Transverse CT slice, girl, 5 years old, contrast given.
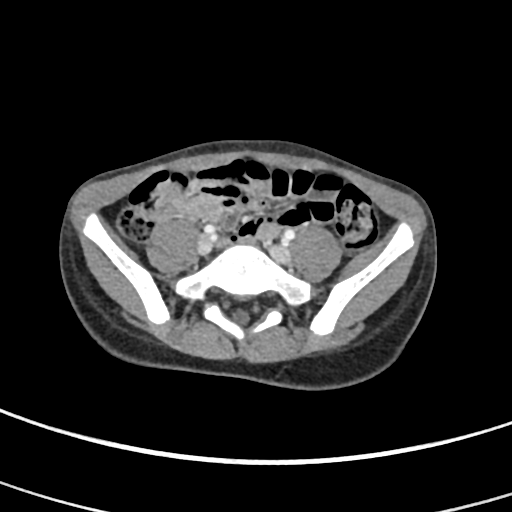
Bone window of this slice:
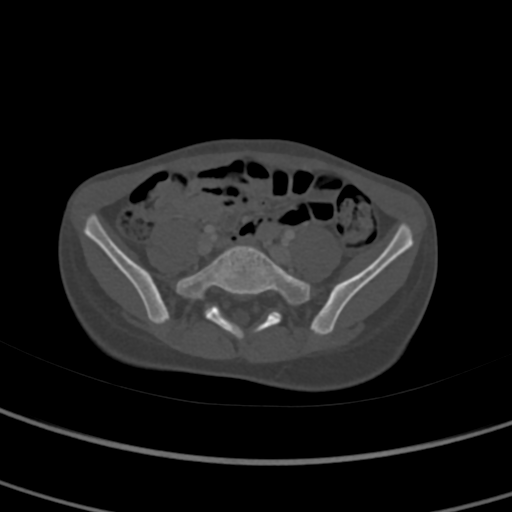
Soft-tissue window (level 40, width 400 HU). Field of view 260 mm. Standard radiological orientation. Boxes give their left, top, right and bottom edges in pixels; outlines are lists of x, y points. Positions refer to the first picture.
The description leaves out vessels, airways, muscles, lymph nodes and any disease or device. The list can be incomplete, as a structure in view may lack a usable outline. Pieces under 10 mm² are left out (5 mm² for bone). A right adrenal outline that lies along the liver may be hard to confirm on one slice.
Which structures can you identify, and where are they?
Small intestine: outline (238, 157) (253, 158) (278, 167) (322, 169) (344, 178) (333, 198) (335, 213) (331, 224) (321, 225) (308, 220) (298, 228) (286, 226) (279, 236) (258, 244) (239, 243) (219, 248) (216, 242) (220, 236) (235, 234) (244, 223) (264, 216) (265, 212) (247, 211) (237, 226) (229, 231) (207, 217) (160, 221) (163, 210) (188, 189) (194, 172); 26.0 cm²
Large intestine: outline (163, 169) (181, 172) (187, 177) (188, 185) (181, 194) (161, 210) (151, 238) (146, 243) (132, 241) (118, 230) (115, 219) (126, 204) (128, 194) (146, 177); outline (346, 183) (358, 186) (371, 198) (379, 221) (377, 240) (368, 248) (352, 255) (344, 253) (333, 227) (336, 217) (335, 198); 14.4 cm²
Bones: outline (92, 214) (97, 217) (111, 240) (130, 259) (150, 275) (166, 307) (169, 315) (168, 319) (162, 323) (155, 323) (149, 319) (142, 299) (133, 284) (107, 254) (84, 233) (83, 230) (86, 220); outline (234, 246) (251, 247) (262, 252) (285, 272) (308, 284) (309, 298) (300, 303) (290, 303) (279, 291) (273, 289) (255, 294) (238, 294) (217, 285) (207, 287) (201, 297) (193, 298) (177, 292) (176, 285) (181, 279) (199, 272); outline (213, 305) (218, 308) (221, 315) (224, 318) (236, 325) (241, 330) (243, 334) (241, 338) (225, 330) (205, 316) (205, 311); left=254, top=311, right=281, bottom=331; outline (402, 223) (409, 227) (413, 244) (350, 298) (337, 317) (330, 332) (321, 335) (315, 333) (310, 326) (327, 301) (334, 286) (368, 266) (385, 249)
Skin surface: outline (251, 139) (283, 140) (309, 146) (399, 182) (416, 192) (431, 213) (437, 260) (429, 300) (400, 355) (386, 369) (366, 381) (333, 390) (305, 391) (233, 377) (135, 365) (99, 346) (84, 329) (68, 300) (59, 264) (60, 229) (70, 198) (84, 182) (103, 172) (187, 146) (217, 140)